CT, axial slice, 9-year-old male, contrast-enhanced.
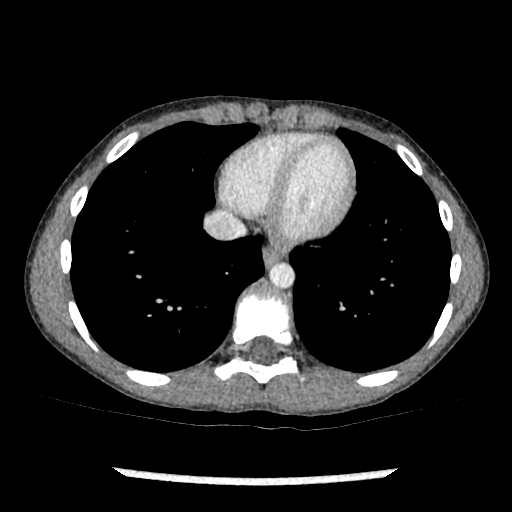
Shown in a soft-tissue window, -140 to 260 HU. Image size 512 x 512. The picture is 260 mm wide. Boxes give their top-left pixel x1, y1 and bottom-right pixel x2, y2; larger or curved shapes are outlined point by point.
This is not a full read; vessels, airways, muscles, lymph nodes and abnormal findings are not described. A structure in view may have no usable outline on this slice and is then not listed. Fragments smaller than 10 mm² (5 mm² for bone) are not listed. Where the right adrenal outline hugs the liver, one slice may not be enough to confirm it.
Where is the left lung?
Outline [342, 128, 386, 146, 423, 181, 435, 201, 451, 251, 447, 298, 423, 344, 396, 363, 367, 371, 343, 369, 319, 359, 302, 340, 294, 312, 296, 270, 290, 262, 290, 255, 296, 250, 302, 253, 307, 249, 319, 254, 326, 248, 330, 237, 346, 219, 358, 193, 354, 158, 338, 134] with a hole [383, 275, 396, 280, 392, 288, 388, 282, 377, 281]; about 63.4 cm² on this slice.
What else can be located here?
Right lung: outline [181, 122, 208, 126, 248, 123, 256, 126, 255, 134, 231, 150, 215, 169, 211, 183, 214, 202, 203, 212, 201, 229, 219, 242, 241, 238, 254, 240, 261, 252, 263, 274, 239, 292, 225, 336, 206, 357, 179, 369, 153, 371, 117, 359, 90, 332, 72, 288, 72, 235, 78, 215, 98, 177, 145, 138]; about 84.8 cm² on this slice
Heart: outline [290, 131, 313, 131, 333, 136, 348, 152, 355, 171, 353, 195, 343, 218, 325, 235, 306, 241, 277, 239, 251, 227, 227, 212, 216, 193, 218, 171, 230, 155, 259, 136]; about 31.5 cm² on this slice
Spinal canal: x1=248 y1=337 x2=277 y2=362
Esophagus: x1=263 y1=246 x2=281 y2=266
Skeleton: x1=60 y1=240 x2=71 y2=272; outline [70, 302, 73, 302, 76, 306, 87, 329, 88, 336, 96, 349, 92, 348, 86, 342, 74, 325, 70, 317, 68, 308]; x1=70 y1=187 x2=87 y2=215; outline [134, 132, 137, 136, 131, 146, 117, 158, 112, 161, 108, 161, 107, 156, 110, 150, 120, 140]; x1=127 y1=370 x2=169 y2=386; outline [286, 357, 289, 357, 294, 360, 297, 370, 291, 373, 289, 372, 275, 375, 266, 382, 259, 382, 252, 375, 242, 371, 233, 373, 226, 379, 220, 378, 215, 372, 217, 368, 227, 364, 236, 358, 264, 366, 270, 366, 278, 363]; x1=234 y1=295 x2=290 y2=343; x1=358 y1=371 x2=397 y2=386; x1=398 y1=145 x2=421 y2=174; x1=430 y1=304 x2=452 y2=345; x1=439 y1=201 x2=452 y2=229; x1=450 y1=254 x2=461 y2=282
Outer skin contour: outline [225, 95, 318, 100, 379, 116, 400, 128, 423, 149, 467, 206, 479, 229, 488, 258, 489, 280, 483, 304, 449, 351, 418, 380, 397, 394, 370, 407, 317, 417, 264, 412, 212, 413, 161, 407, 129, 397, 75, 364, 45, 338, 34, 322, 24, 290, 28, 251, 46, 208, 75, 166, 114, 128, 144, 110, 178, 100]